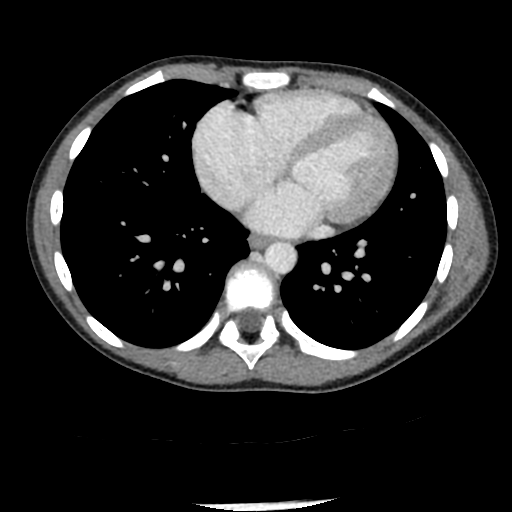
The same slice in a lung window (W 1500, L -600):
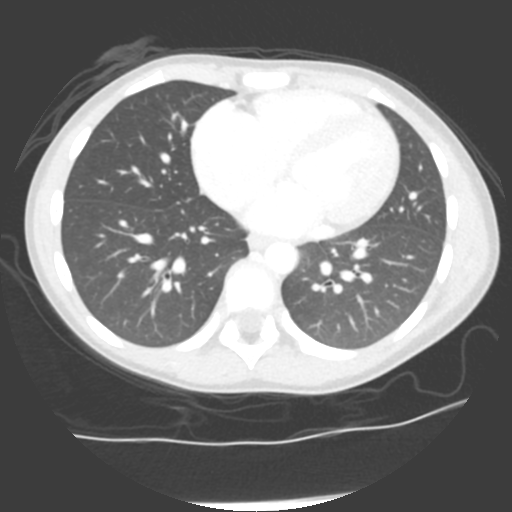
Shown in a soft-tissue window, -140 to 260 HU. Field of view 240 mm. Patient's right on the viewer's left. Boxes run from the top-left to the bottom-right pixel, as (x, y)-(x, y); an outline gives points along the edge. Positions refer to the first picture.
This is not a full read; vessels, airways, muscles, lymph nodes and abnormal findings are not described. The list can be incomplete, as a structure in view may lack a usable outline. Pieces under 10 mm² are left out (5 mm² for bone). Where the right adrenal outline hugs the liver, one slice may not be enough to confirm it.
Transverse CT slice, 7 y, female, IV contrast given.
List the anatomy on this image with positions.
- Spinal canal: (237, 308)-(262, 332)
- Right lung: outline (171, 80) (188, 80) (233, 91) (230, 97) (214, 103) (196, 121) (189, 148) (199, 192) (230, 214) (247, 233) (245, 241) (249, 251) (229, 266) (213, 310) (190, 337) (164, 347) (147, 347) (117, 335) (88, 310) (64, 257) (60, 229) (66, 182) (92, 131) (121, 100) with a hole (138, 233) (148, 233) (152, 242) (140, 243) (134, 238) with a hole (176, 257) (182, 257) (186, 262) (186, 270) (182, 274) (168, 272) with a hole (158, 259) (164, 259) (166, 266) (156, 281) (151, 265) with a hole (164, 277) (178, 281) (180, 290) (173, 285) (168, 292) (163, 292) (161, 280); 72.1 cm²
- Left lung: outline (378, 105) (398, 114) (429, 149) (443, 186) (445, 238) (433, 278) (415, 308) (380, 339) (364, 347) (348, 349) (327, 345) (303, 331) (290, 316) (280, 288) (300, 261) (300, 246) (329, 240) (357, 228) (379, 210) (392, 191) (400, 167) (400, 145) with a hole (360, 237) (368, 240) (368, 254) (356, 260) (351, 256) (355, 248) (352, 243) with a hole (324, 260) (332, 265) (329, 276) (319, 271) (319, 263) with a hole (355, 263) (361, 271) (372, 275) (368, 284) (353, 269) with a hole (343, 269) (351, 269) (356, 277) (351, 282) (342, 280) (339, 272) with a hole (313, 283) (323, 283) (326, 290) (315, 292) (311, 288); 40.7 cm²
- Heart: outline (286, 88) (323, 88) (357, 96) (376, 109) (395, 139) (398, 164) (387, 195) (365, 220) (341, 233) (312, 240) (283, 240) (254, 231) (210, 198) (196, 176) (191, 140) (203, 115) (220, 102) (240, 94); 55.6 cm²
- Esophagus: (248, 232)-(272, 252)
- Bones: (50, 191)-(62, 224); (54, 252)-(71, 290); (69, 128)-(89, 158); (87, 316)-(121, 347); (126, 71)-(163, 93); outline (216, 313) (219, 316) (217, 326) (212, 334) (202, 344) (188, 350) (179, 350) (177, 348) (181, 344) (198, 334) (212, 320); outline (268, 316) (272, 317) (278, 335) (275, 341) (258, 357) (253, 367) (250, 369) (240, 355) (221, 341) (221, 332) (224, 326) (229, 321) (232, 321) (235, 324) (238, 332) (237, 341) (241, 344) (256, 345) (263, 341) (261, 337) (261, 332) (264, 322); (227, 269)-(272, 310); (244, 72)-(288, 88); outline (285, 311) (290, 320) (303, 333) (316, 342) (331, 348) (351, 351) (354, 353) (354, 355) (345, 359) (333, 360) (321, 358) (304, 352) (301, 349) (299, 342) (286, 330) (282, 323) (282, 314); (368, 88)-(393, 106); outline (424, 302) (426, 304) (426, 308) (418, 322) (405, 335) (395, 340) (394, 338) (400, 327); (430, 144)-(448, 176); (437, 245)-(452, 281); (447, 196)-(458, 228)
- Skin surface: outline (184, 55) (354, 66) (390, 80) (427, 107) (470, 158) (485, 186) (495, 218) (495, 268) (487, 287) (470, 311) (441, 337) (390, 369) (350, 387) (320, 393) (190, 389) (125, 367) (85, 341) (46, 295) (30, 258) (26, 212) (35, 174) (61, 130) (94, 96) (140, 67)